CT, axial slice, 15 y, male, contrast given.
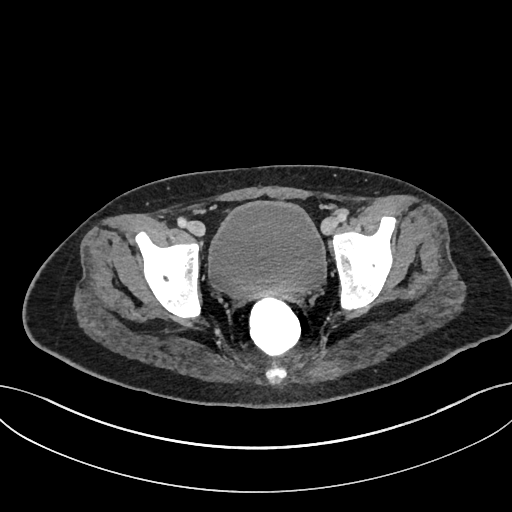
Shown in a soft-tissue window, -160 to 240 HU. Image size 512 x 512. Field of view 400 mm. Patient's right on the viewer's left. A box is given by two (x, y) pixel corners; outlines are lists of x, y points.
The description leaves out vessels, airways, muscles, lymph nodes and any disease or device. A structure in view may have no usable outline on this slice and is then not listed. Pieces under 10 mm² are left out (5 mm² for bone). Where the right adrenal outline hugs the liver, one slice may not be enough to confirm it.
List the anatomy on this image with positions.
Bladder at outline (252, 201) (292, 203) (307, 214) (324, 248) (326, 277) (322, 284) (303, 292) (245, 297) (229, 296) (213, 287) (208, 276) (208, 258) (214, 236) (234, 209). Rectum at outline (266, 298) (274, 298) (287, 305) (298, 319) (300, 325) (300, 335) (296, 343) (285, 351) (274, 355) (270, 355) (260, 348) (251, 338) (249, 331) (249, 318) (252, 307) (258, 301). Bone: outline (142, 231) (158, 247) (197, 244) (196, 285) (200, 311) (196, 316) (180, 317) (167, 310) (154, 295) (145, 278) (143, 257) (135, 239); (268, 369)-(285, 377); outline (384, 216) (395, 219) (390, 236) (392, 261) (385, 281) (378, 294) (366, 305) (351, 309) (344, 308) (341, 305) (342, 286) (333, 245) (334, 236) (346, 232) (373, 235). The body surface (skin) is at outline (279, 164) (340, 166) (384, 174) (416, 186) (448, 205) (475, 229) (510, 272) (511, 330) (393, 385) (328, 403) (282, 409) (196, 405) (133, 391) (69, 365) (30, 339) (24, 328) (22, 311) (34, 276) (76, 228) (111, 200) (149, 182) (180, 174).